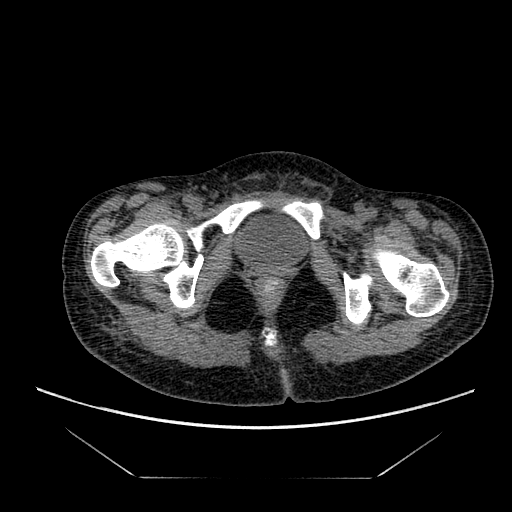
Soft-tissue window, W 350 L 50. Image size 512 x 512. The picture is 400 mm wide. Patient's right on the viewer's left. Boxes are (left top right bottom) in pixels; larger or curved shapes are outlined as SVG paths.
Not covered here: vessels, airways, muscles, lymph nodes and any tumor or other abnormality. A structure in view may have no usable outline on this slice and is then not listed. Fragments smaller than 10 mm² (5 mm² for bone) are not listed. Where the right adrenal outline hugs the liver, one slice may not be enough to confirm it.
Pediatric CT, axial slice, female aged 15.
Anatomy:
[{"structure": "urinary bladder", "location": ["outline M261 213L284 215L300 227L308 245L307 252L300 260L288 267L255 268L245 263L237 255L234 248L237 232L251 217Z"]},
{"structure": "rectum", "location": ["outline M268 275L279 276L285 282L274 307L270 311H266L262 307L254 289V281L261 276Z"]},
{"structure": "right proximal femur", "location": ["outline M153 224H166L179 235L183 244V254L180 261L176 265H165L157 269L141 271L129 267L121 260H116L112 265V270L119 283L114 286L99 283L91 266V258L95 249L106 241L113 244L123 242Z"]},
{"structure": "left proximal femur", "location": ["outline M378 251L393 252L420 264H433L448 294L443 307L428 316L409 314L406 311V295L392 284L383 273L375 255Z"]},
{"structure": "other bones", "location": ["outline M199 255L202 256L203 262L199 270L194 287L193 303L188 307H178L170 298V287L168 283L164 280V277L172 271L181 261L191 267Z", "outline M204 224L205 225L201 230V246L199 249L196 248L193 240L190 237L186 236L183 239L180 236L185 226H201Z", "outline M247 201L258 202L259 206L256 209L252 210L231 232H224L222 227L218 223H208L231 205Z", "(267 334 272 343)", "outline M294 202H302L305 204L317 203L320 206L321 216L319 219V236L317 238H313L307 232L302 224L285 210V207L287 205Z", "outline M345 273L352 279H359L364 275L370 278V281L367 286L369 310L366 316L359 323H354L346 315V296L343 280V275Z"]},
{"structure": "skin surface", "location": ["outline M273 151L310 156L370 188L431 194L463 208L483 235L493 277L491 303L477 333L431 368L388 389L335 401H286L263 407L212 405L169 397L144 387L92 355L72 328L62 288L64 243L80 209L98 194L123 184L160 176L196 174L240 156Z"]}]